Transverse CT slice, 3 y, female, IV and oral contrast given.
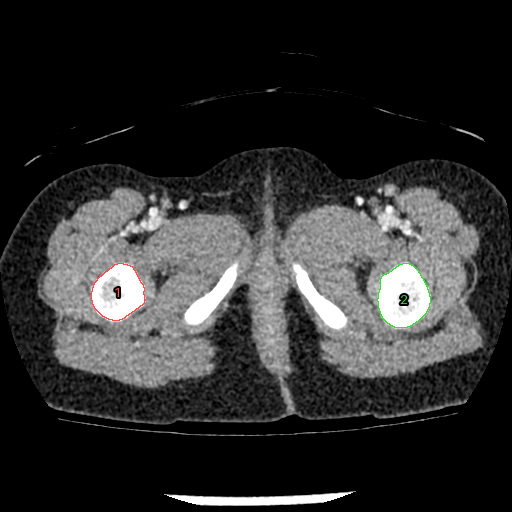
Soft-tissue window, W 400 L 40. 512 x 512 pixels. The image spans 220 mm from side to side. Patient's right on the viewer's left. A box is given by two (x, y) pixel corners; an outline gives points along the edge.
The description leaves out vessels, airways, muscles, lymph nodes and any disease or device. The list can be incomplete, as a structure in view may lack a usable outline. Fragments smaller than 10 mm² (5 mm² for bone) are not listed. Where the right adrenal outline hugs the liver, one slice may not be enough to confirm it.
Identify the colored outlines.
1: right proximal femur
2: left proximal femur
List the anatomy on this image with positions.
| Label | Position |
|---|---|
| Right proximal femur | outline (117, 263) (123, 263) (133, 267) (143, 284) (145, 300) (142, 305) (124, 318) (112, 320) (102, 316) (94, 308) (91, 300) (91, 291) (97, 278) |
| Left proximal femur | outline (402, 263) (409, 263) (418, 270) (427, 286) (430, 303) (426, 313) (418, 321) (407, 327) (394, 327) (382, 318) (377, 298) (381, 276) |
| Other bones | outline (232, 266) (235, 267) (236, 271) (235, 279) (229, 290) (206, 318) (198, 323) (188, 322) (185, 318) (185, 314) (189, 307) (194, 302) (210, 292) (216, 286) (224, 273); outline (295, 266) (299, 266) (304, 270) (316, 291) (342, 312) (345, 317) (345, 323) (341, 327) (331, 327) (321, 318) (298, 286) (294, 269) |
| Outer skin contour | outline (272, 147) (305, 151) (334, 170) (354, 177) (375, 174) (412, 160) (443, 159) (475, 170) (498, 190) (510, 208) (511, 271) (507, 298) (510, 303) (485, 367) (468, 395) (450, 407) (404, 417) (285, 419) (249, 425) (129, 423) (76, 415) (52, 405) (34, 382) (1, 303) (4, 298) (0, 272) (1, 245) (32, 200) (60, 176) (85, 166) (114, 163) (157, 175) (181, 176) (200, 172) (241, 152) |